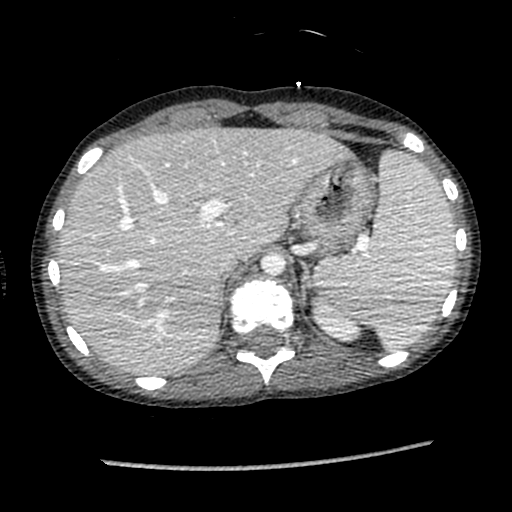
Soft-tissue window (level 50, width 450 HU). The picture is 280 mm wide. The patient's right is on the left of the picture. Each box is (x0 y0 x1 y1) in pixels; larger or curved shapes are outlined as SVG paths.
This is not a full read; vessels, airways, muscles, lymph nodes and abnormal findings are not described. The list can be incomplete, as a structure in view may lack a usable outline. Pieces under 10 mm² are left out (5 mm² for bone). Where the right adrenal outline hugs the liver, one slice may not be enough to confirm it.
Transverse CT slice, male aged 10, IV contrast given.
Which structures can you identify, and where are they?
[{"structure": "vertebral canal", "location": ["(248 327 280 355)"]},
{"structure": "liver", "location": ["outline M228 128L314 132L343 145L352 155L332 161L314 172L292 201L285 230L227 277L222 291L218 336L212 350L201 362L184 372L167 376L139 375L117 369L104 361L75 329L64 304L59 245L70 200L89 171L122 142L175 131Z"]},
{"structure": "spleen", "location": ["outline M388 148L415 156L432 171L449 202L456 230V270L449 293L425 332L409 347L391 354L372 328L339 312L312 283V272L320 259L359 251L369 241L378 203L380 154Z"]},
{"structure": "stomach", "location": ["outline M341 161L360 162L375 179L376 201L366 226L349 246L329 254L317 255L316 247L311 242L289 244L288 235L292 225L290 212L297 195L317 171Z"]},
{"structure": "left adrenal", "location": ["(299 260 311 306)"]},
{"structure": "left kidney", "location": ["outline M314 300L323 301L357 325L360 329L359 335L351 341H339L327 335L317 325L314 319Z"]},
{"structure": "bone", "location": ["(48 260 59 284)", "(52 209 64 230)", "(67 327 88 354)", "outline M94 148L100 149L101 154L98 159L84 173H80L78 171V164L82 156Z", "(137 376 165 390)", "(233 280 292 331)", "outline M281 348H289L294 352V354L289 359L281 361L275 366L267 382L265 381L261 372L255 365L243 362L239 360L236 356L239 352H251L257 357L266 360L275 355Z", "(379 351 407 366)", "(403 133 423 152)", "(442 178 457 200)", "(442 290 456 316)", "(457 229 466 250)"]},
{"structure": "body surface (skin)", "location": ["outline M201 85L241 90L296 85L347 90L397 110L426 132L456 167L469 190L477 216L481 250L479 274L469 310L459 331L444 349L415 371L371 387L328 397L271 399L239 407L166 409L130 403L93 389L63 365L42 327L30 275L32 241L43 202L76 146L100 124L151 96Z"]}]